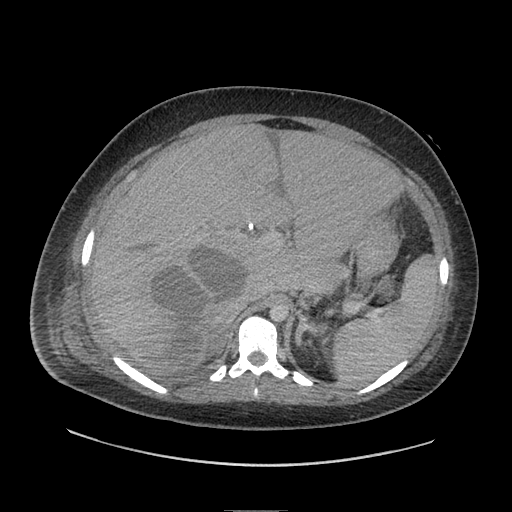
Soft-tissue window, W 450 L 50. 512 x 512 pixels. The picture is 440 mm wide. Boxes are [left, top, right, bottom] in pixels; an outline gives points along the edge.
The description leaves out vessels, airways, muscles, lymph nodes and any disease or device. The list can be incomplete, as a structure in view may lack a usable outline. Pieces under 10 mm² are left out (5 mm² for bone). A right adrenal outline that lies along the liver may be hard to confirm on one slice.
CT, axial slice, male aged 15, IV and oral contrast given.
Outlined structures:
- Spinal canal: outline 255,351 261,352 265,357 265,361 261,365 255,365 249,359 249,355
- Liver: outline 243,123 313,132 359,148 387,163 403,180 404,189 355,233 341,258 351,270 332,293 325,295 305,290 265,293 244,306 209,341 205,346 204,359 193,371 178,377 154,375 124,354 110,340 98,319 91,295 91,262 97,238 120,197 157,158 212,130
- Spleen: outline 426,254 435,256 437,284 422,335 405,355 383,372 359,385 343,386 334,371 335,332 344,324 396,301 401,296 409,265
- Stomach: outline 380,214 387,215 394,222 398,233 399,248 391,264 382,272 369,278 364,285 360,282 358,276 354,245 364,226 372,218
- Pancreas: outline 385,273 390,273 396,276 399,283 399,289 393,299 386,302 378,303 376,301 378,296 374,292 374,287 378,278
- Right adrenal gland: outline 226,330 227,334 225,343 220,353 213,358 207,358 206,351 208,346
- Left adrenal gland: outline 298,314 303,314 309,320 317,322 325,329 318,335 314,336 305,328 301,336 301,345 298,345 295,342 296,329 300,320
- Bones: outline 90,232 93,232 93,242 89,259 84,264 82,262 82,250 86,238; outline 115,357 119,358 156,384 161,386 166,391 164,393 160,393 136,381 117,365 114,361; outline 221,366 225,366 224,376 218,381 210,379 210,377; outline 250,317 262,318 275,327 277,348 275,355 276,360 287,371 287,374 282,378 274,375 269,370 263,371 258,375 249,369 235,377 229,374 232,366 237,362 240,356 238,349 240,344 238,334 240,326 with a hole 258,349 267,356 267,361 258,367 252,365 247,359 252,351; [254, 389, 257, 394]; outline 294,372 300,373 307,378 312,384 307,386 299,384 293,379; outline 403,361 405,361 406,364 391,379 369,391 360,393 359,392 372,384 382,374; outline 443,259 445,259 448,265 448,275 445,283 442,283 439,273 439,266
- Skin surface: outline 223,86 293,88 361,100 409,124 436,151 471,226 479,284 475,316 461,356 443,382 419,401 368,421 331,427 282,431 197,427 115,407 60,383 41,364 30,336 32,288 44,244 72,187 108,142 141,113 187,92